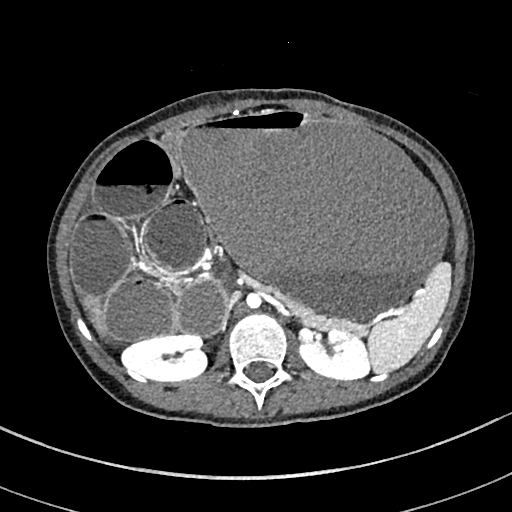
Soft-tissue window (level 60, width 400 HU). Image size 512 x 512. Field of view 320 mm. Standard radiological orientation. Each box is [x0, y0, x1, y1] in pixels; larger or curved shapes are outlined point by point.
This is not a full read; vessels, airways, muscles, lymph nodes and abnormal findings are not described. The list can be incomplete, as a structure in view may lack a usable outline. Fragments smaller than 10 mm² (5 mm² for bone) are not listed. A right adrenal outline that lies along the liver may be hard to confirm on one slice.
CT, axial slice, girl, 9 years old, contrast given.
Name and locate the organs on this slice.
Small intestine at outline 140,139 155,143 167,155 172,172 168,195 193,202 203,223 205,247 192,267 183,271 169,270 158,265 144,245 148,216 120,221 131,250 129,274 143,276 165,291 173,307 174,327 164,335 110,345 95,329 72,284 70,238 76,222 95,208 90,190 103,165 115,153. Right kidney: outline 175,335 191,335 201,339 202,344 199,349 206,357 206,366 199,375 174,381 155,380 133,371 123,364 122,354 131,345. Large intestine: outline 176,129 185,130 176,143 177,157 182,175 180,179 178,179 174,174 173,164 169,154 165,148 159,143 164,132. Duodenum at [176, 280, 225, 335]; [194, 110, 304, 129]. The stomach is at outline 312,118 357,124 390,139 434,185 445,208 447,233 439,260 423,283 403,302 368,319 319,313 245,270 217,237 180,160 179,143 186,133 193,130 298,130. The pancreas is at outline 239,272 242,272 261,284 280,292 297,304 316,314 345,320 348,322 363,324 367,327 368,332 363,336 359,336 349,330 332,328 325,331 307,325 300,321 278,298 265,291 249,286 240,276. Spinal canal at [250, 361, 270, 382]. The left kidney is at outline 302,329 310,330 314,341 329,356 335,353 335,348 328,339 328,333 331,330 353,334 365,346 369,363 368,372 360,378 349,380 337,379 316,372 304,361 300,353 299,332. Spleen at outline 443,261 449,263 451,277 447,303 438,321 418,351 406,363 386,373 375,372 371,366 368,347 370,332 378,324 401,316 415,297 426,289 428,277. Bones at [78, 320, 91, 339]; [128, 368, 145, 381]; outline 256,314 272,318 283,331 286,345 280,367 291,378 291,381 283,380 276,386 270,387 265,392 259,408 255,397 249,390 230,382 236,373 230,350 231,334 241,320 with a hole 257,359 271,362 278,368 271,378 257,384 241,371 250,361; [371, 374, 386, 381]; [428, 328, 441, 347]. Skin surface: outline 239,88 312,90 386,114 427,140 457,176 473,228 474,257 469,302 463,323 443,361 425,382 408,394 348,417 279,427 236,429 167,421 138,413 115,400 93,379 69,345 52,299 46,248 52,219 72,178 103,140 131,122 189,96.